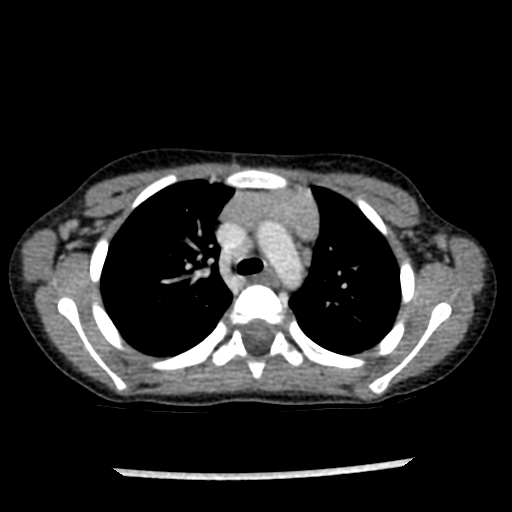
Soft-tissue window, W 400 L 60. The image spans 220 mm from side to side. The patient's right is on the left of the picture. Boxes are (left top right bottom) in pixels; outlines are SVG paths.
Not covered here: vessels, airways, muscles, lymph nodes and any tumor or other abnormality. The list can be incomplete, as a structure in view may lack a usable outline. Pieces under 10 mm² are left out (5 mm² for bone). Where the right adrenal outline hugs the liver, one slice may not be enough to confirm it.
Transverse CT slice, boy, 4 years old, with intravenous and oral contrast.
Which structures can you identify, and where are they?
Spinal canal: (243 319 272 354). The right lung is at outline M191 180L222 184L231 190L213 222L217 256L204 258L200 251L195 257L199 265L188 261L184 265L187 271H192L188 277L195 282L206 278L215 264L231 293V300L215 326L198 342L171 355H153L130 344L110 317L102 297V271L112 240L135 209L161 190Z. The left lung is at outline M316 188L341 196L365 217L387 244L399 272V303L389 329L371 346L354 353H338L313 340L300 326L290 305V300L310 274L320 236L321 214L314 195Z. Thymus: outline M291 187L303 188L310 192L314 198L318 214V228L313 241L302 240L291 229L273 217L261 219L250 231L238 221L220 219L230 201L242 191L271 192Z. Esophagus at (247 268 280 288). Bones: outline M63 297L69 298L75 304L78 319L87 341L109 370L124 383L125 386L123 388L119 389L117 387L112 377L90 354L73 324L58 310V302Z; (90 240 107 281); outline M94 304L104 311L113 324L120 341V348L111 344L100 331L93 314Z; outline M171 175L175 177L174 181L165 185L135 206H133L136 198L147 187Z; outline M220 322L225 327V333L202 361L175 369H161L153 365L157 362H162L173 358L195 347L202 342L216 328Z; outline M235 331L239 332L240 334L245 354H236L225 363L217 365L213 361V355L221 347L228 344Z; (228 170 285 188); (231 285 282 323); (249 362 264 377); (270 333 302 365); outline M294 321L303 334L318 346L335 354L361 360L362 363L356 367L341 368L331 365H325L310 359L304 353V351L290 332V324Z; outline M359 200L365 202L378 215L385 226V233L380 230L363 212L358 203Z; outline M440 303H446L451 308L450 314L430 334L411 359L388 381L387 385L379 392L374 391L370 387V385L377 379L389 373L398 366L418 344L428 327L433 309Z; (380 322 403 354); (400 264 414 301). Skin surface at outline M155 148L270 154L348 153L392 166L414 184L439 214L472 235L487 253L495 275L496 294L481 338L468 356L444 378L420 390L365 408L253 403L184 407L116 402L90 392L64 374L30 334L10 290V259L24 231L94 172L120 157Z.